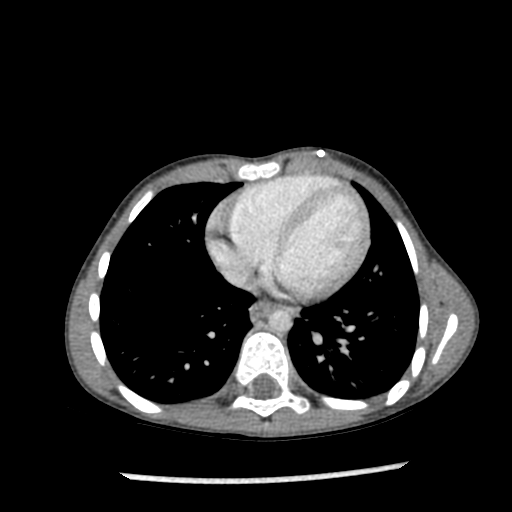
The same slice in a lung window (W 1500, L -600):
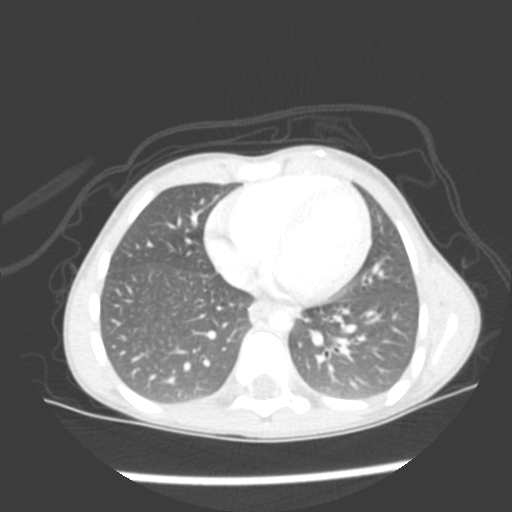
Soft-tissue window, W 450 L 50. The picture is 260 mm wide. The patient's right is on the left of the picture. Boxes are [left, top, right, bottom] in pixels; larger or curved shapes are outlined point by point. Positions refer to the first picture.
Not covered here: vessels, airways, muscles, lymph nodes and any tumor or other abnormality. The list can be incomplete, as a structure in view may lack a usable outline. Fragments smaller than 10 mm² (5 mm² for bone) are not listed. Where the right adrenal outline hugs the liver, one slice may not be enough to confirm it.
Transverse CT slice, female, 7 years old, IV and oral contrast given.
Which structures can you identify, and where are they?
| Organ or tissue | Where |
|---|---|
| Right lung | outline 198,181 234,181 240,184 211,212 205,228 205,244 223,277 253,295 255,299 249,308 252,326 243,339 231,374 219,390 184,403 157,403 126,386 112,369 99,330 100,291 114,247 143,208 169,186; 62.9 cm² |
| Heart | outline 305,173 321,173 342,180 363,202 369,217 370,235 360,265 337,289 315,303 296,305 234,285 219,271 210,256 205,237 210,215 226,197 250,183; 43.4 cm² |
| Esophagus | [251, 302, 270, 318] |
| Spinal canal | [253, 375, 275, 397] |
| Left lung | outline 364,192 392,222 409,261 418,303 413,351 399,377 386,389 366,392 352,379 344,388 334,375 331,358 333,355 344,356 351,362 350,346 363,342 366,337 357,335 355,340 353,337 336,336 330,345 326,345 322,333 310,329 311,342 321,347 314,356 315,361 318,366 326,364 330,378 330,385 314,387 294,364 288,337 297,321 310,320 302,313 305,309 320,306 341,295 362,267 372,244 372,222 with a hole 377,262 384,272 381,278 371,273 with a hole 369,309 380,316 370,324 364,315 with a hole 335,313 340,314 345,323 355,323 358,326 356,331 343,334 339,324 330,321; 31.8 cm² |
| Bones | [88, 293, 99, 320]; [90, 332, 105, 365]; [98, 252, 109, 277]; outline 119,386 125,387 138,396 152,403 158,407 160,411 149,413 138,409 126,399 120,391; outline 149,191 151,192 150,199 135,217 131,221 129,221 128,218 134,206; outline 259,332 274,336 282,345 288,363 287,388 294,396 306,400 308,408 305,411 298,413 289,406 282,406 263,416 252,409 233,406 240,396 255,400 267,400 279,397 283,391 277,380 266,372 259,373 245,384 241,383 236,375 245,342 250,336; [238, 162, 279, 179]; [324, 398, 366, 410]; [386, 380, 409, 404]; outline 398,222 401,223 405,228 413,245 417,260 416,272 412,266 410,257 400,233; [412, 347, 425, 376]; [419, 305, 428, 337]; outline 451,314 454,314 457,318 456,329 447,340 437,361 433,363 432,359 444,335 447,321 |
| Skin surface | outline 309,146 343,152 378,171 395,188 429,242 469,290 477,308 478,329 468,355 454,374 430,396 387,421 344,433 289,440 165,429 114,409 90,394 74,375 68,360 66,310 82,265 130,191 155,171 191,156 259,156 |